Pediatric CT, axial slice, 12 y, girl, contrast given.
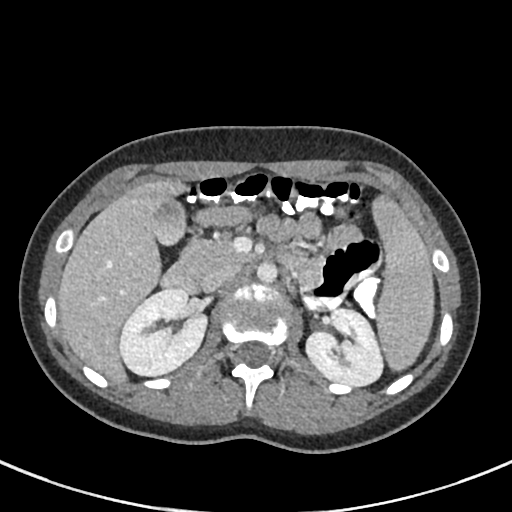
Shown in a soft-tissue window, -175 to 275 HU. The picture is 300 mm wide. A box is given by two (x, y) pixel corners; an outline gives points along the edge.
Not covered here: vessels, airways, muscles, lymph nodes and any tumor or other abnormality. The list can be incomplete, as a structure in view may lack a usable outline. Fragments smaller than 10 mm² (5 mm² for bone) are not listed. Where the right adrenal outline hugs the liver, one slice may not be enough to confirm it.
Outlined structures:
[{"structure": "vertebral canal", "location": ["outline (247, 340) (260, 340) (265, 343) (268, 347) (269, 357) (267, 361) (259, 367) (249, 367) (243, 364) (240, 359) (240, 346) (243, 342)"]},
{"structure": "liver", "location": ["outline (156, 181) (175, 182) (185, 188) (178, 194) (160, 199) (148, 214) (149, 229) (160, 259) (160, 274) (150, 292) (125, 316) (117, 332) (117, 356) (127, 379) (121, 384) (85, 364) (70, 347) (58, 320) (58, 287) (84, 229) (130, 189)"], "area": "area 44.3 cm²"},
{"structure": "gallbladder", "location": ["outline (164, 198) (172, 198) (180, 203) (185, 210) (186, 217) (186, 226) (182, 237) (176, 243) (169, 246) (161, 244) (155, 238) (149, 222) (150, 212) (153, 207)"], "area": "area 4.9 cm²"},
{"structure": "spleen", "location": ["outline (380, 195) (390, 198) (416, 229) (430, 263) (433, 280) (433, 316) (427, 339) (414, 362) (399, 371) (388, 364) (377, 328) (377, 310) (386, 264) (384, 244) (371, 205)"], "area": "area 25.5 cm²"},
{"structure": "pancreas", "location": ["(209, 238)-(232, 250)"]},
{"structure": "duodenum", "location": ["outline (193, 238) (205, 239) (215, 252) (235, 250) (240, 253) (261, 254) (269, 242) (272, 244) (294, 244) (306, 249) (308, 258) (304, 266) (297, 271) (290, 271) (279, 262) (267, 258) (222, 265) (203, 275) (200, 280) (201, 291) (195, 294) (188, 294) (183, 288) (177, 286) (161, 287) (161, 277)"], "area": "area 11.6 cm²"},
{"structure": "small bowel", "location": ["outline (220, 205) (261, 206) (296, 220) (303, 212) (312, 210) (319, 214) (325, 231) (335, 223) (334, 211) (339, 205) (353, 206) (361, 214) (363, 235) (379, 240) (382, 262) (375, 271) (355, 282) (336, 307) (324, 312) (310, 311) (300, 299) (298, 273) (318, 251) (319, 245) (310, 240) (275, 242) (231, 227) (201, 227) (191, 222) (191, 210)"], "area": "area 30.1 cm²"},
{"structure": "large bowel", "location": ["outline (256, 172) (305, 181) (355, 181) (363, 187) (364, 199) (359, 207) (344, 202) (329, 213) (308, 208) (293, 215) (285, 214) (270, 201) (201, 205) (188, 205) (186, 202) (186, 190) (193, 181) (213, 176) (237, 177)", "outline (373, 274) (377, 274) (380, 276) (381, 287) (376, 304) (375, 317) (373, 319) (370, 319) (355, 302) (352, 296) (352, 289) (362, 279)"], "area": "area 20.9 cm²"},
{"structure": "right kidney", "location": ["outline (168, 289) (182, 290) (193, 307) (207, 316) (205, 332) (196, 351) (177, 368) (157, 376) (140, 375) (129, 369) (121, 358) (120, 334) (127, 319) (144, 300)"], "area": "area 19.3 cm²"},
{"structure": "left kidney", "location": ["outline (341, 307) (362, 315) (375, 336) (383, 363) (380, 376) (370, 384) (351, 386) (332, 381) (314, 366) (306, 352) (306, 342) (314, 332) (327, 332) (338, 344) (343, 342) (344, 336) (330, 322) (332, 311)"], "area": "area 14.4 cm²"},
{"structure": "bone", "location": ["(45, 298)-(56, 326)", "(56, 230)-(72, 252)", "(83, 367)-(107, 387)", "(145, 379)-(169, 388)", "outline (278, 318) (280, 318) (285, 323) (286, 337) (277, 345) (274, 344) (270, 346) (263, 341) (256, 339) (236, 343) (229, 340) (223, 331) (224, 324) (228, 322) (231, 323) (235, 329) (241, 333) (247, 330) (257, 330) (261, 332) (272, 333) (273, 329) (277, 325)", "outline (241, 363) (245, 364) (252, 369) (259, 368) (263, 365) (267, 365) (273, 372) (271, 377) (263, 379) (257, 385) (251, 400) (251, 405) (249, 407) (246, 404) (246, 386) (244, 380) (241, 377) (234, 376) (232, 374) (232, 371) (235, 367)", "(235, 286)-(251, 299)", "(251, 284)-(272, 301)", "(329, 383)-(351, 393)", "(387, 375)-(412, 394)", "(433, 250)-(448, 271)", "outline (446, 314) (451, 319) (452, 330) (449, 339) (444, 344) (442, 344) (440, 341) (440, 329) (443, 318)"]},
{"structure": "body surface (skin)", "location": ["outline (203, 126) (326, 126) (368, 134) (407, 156) (448, 201) (463, 225) (477, 263) (479, 317) (473, 344) (455, 381) (442, 398) (417, 420) (383, 439) (331, 453) (290, 451) (249, 439) (198, 445) (175, 443) (137, 435) (104, 423) (73, 403) (45, 374) (26, 339) (18, 303) (24, 254) (40, 218) (85, 169) (110, 151) (152, 134)"]}]